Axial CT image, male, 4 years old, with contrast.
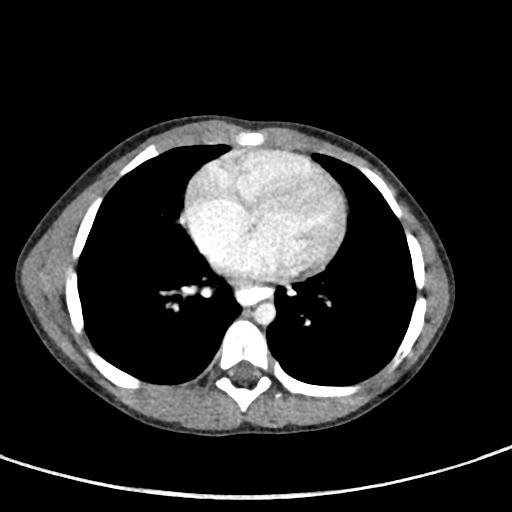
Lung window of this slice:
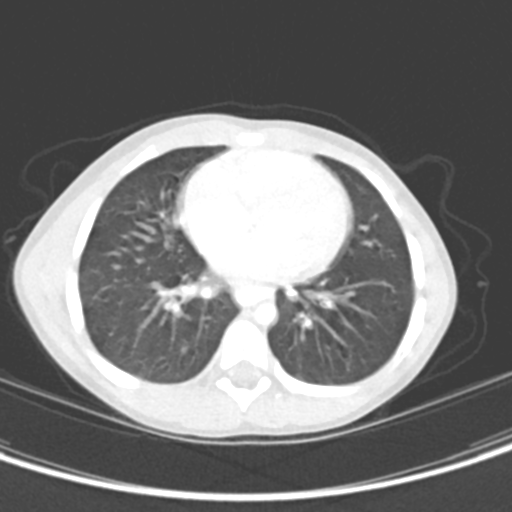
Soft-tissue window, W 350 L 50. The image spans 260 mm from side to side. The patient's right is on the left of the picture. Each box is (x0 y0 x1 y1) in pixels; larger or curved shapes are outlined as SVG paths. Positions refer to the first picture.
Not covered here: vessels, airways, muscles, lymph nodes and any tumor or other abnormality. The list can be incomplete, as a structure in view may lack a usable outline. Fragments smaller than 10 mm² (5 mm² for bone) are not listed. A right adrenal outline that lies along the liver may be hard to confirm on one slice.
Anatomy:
| Label | Position |
|---|---|
| Vertebral canal | outline M241 360L249 362L258 369L260 377L257 380L250 383H240L234 381L228 376V371Z |
| Right lung | outline M188 146L225 148L200 163L192 172L177 196L173 217L174 225L184 232L205 261L207 271L193 283L171 289L156 285L159 301L166 310L178 316L184 302L196 296L207 300L226 288L239 312L225 328L208 363L195 376L178 383H156L117 367L96 349L84 322L78 266L98 211L116 184L143 163L170 150Z |
| Left lung | outline M318 155L354 168L381 195L405 238L413 280L409 320L393 354L374 373L342 385L309 383L294 377L280 364L268 344V329L278 319L277 290L282 289L290 300H297L296 286L309 283L328 268L352 228V205L348 194L340 180L317 159Z with a hole M308 290L329 291L336 296L334 306L324 308L318 300L307 296L305 292Z with a hole M302 311L312 320L310 328L301 326L297 315Z |
| Heart | outline M242 147L297 152L318 164L335 181L343 201L344 230L336 251L322 266L285 279L231 277L216 271L198 248L185 212L188 183L205 164Z |
| Esophagus | outline M249 285L268 286L272 287L274 291L271 297L268 299L258 302L249 307H244L236 299L234 295V289Z |
| Bone | outline M72 274H74L76 277V289L81 307L82 325L79 331H76L72 323L66 299V284L67 280L71 278Z; outline M99 198L100 201L83 246L78 255L75 257L73 254V248L81 223L90 207Z; outline M90 352L134 378L137 381V387H122L107 378L92 361L89 355Z; outline M152 145L157 152L156 155L145 159L124 173L121 172L140 153Z; outline M263 377H266L270 381L269 385L266 389L257 395L244 410L240 408L238 403L226 391L218 387L216 384V382L222 378H226L235 388L253 390L257 386L260 379Z; outline M240 320L251 323L261 334L266 347L265 356L267 366L265 368L255 365L247 359H241L225 369L221 366L223 342L226 334L231 326Z; (239 133 263 145); outline M276 363L285 374L300 382L316 386L354 388L355 390L351 393L340 396H314L293 392L287 388L275 374L274 366Z; outline M363 168L374 173L383 181L391 192L400 210L401 213L399 216L392 209L380 190L361 169Z; outline M420 299H423L425 301V311L423 316L422 327L414 340L410 350L400 362L396 363L393 360L394 357L406 335L416 303Z; outline M408 235L412 236L417 241L420 247L424 272V281L421 287L417 285L414 276L412 257L408 244Z |
| Body surface (skin) | outline M202 115L306 124L358 144L396 176L424 211L441 240L455 287L451 316L441 337L405 385L347 423L306 433L224 437L178 433L147 425L110 405L73 377L48 351L24 312L15 283L18 257L34 228L57 199L89 166L130 136L160 122Z |